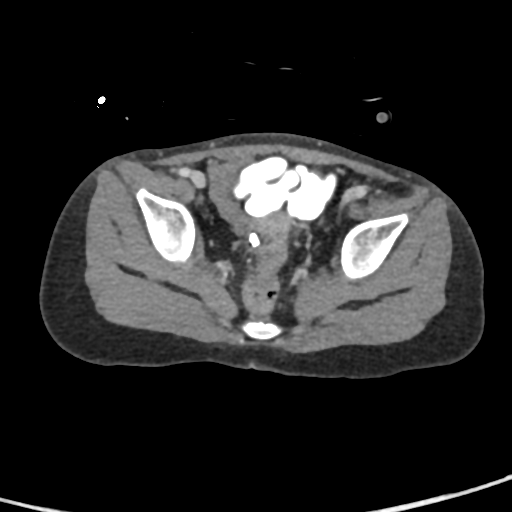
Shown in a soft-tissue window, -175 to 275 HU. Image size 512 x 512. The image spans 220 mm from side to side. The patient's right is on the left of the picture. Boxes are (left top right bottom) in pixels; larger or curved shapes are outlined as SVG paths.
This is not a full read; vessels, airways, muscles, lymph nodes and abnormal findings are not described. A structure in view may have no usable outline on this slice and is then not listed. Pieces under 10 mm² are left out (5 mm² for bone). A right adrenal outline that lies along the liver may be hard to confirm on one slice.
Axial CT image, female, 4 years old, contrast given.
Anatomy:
[{"structure": "urinary bladder", "location": ["outline M251 157L255 158V160L240 169L238 180L232 188L233 196L241 203L242 210L253 220V224L247 236L241 238L235 234L232 226L219 214L212 204L208 185V170L210 166L218 162Z"], "area": "3.9 cm²"},
{"structure": "large intestine", "location": ["outline M271 157H281L291 163L333 173L336 184L319 216L293 229L285 251L261 253L255 251L249 242L255 220L245 211L234 189L243 168Z"], "area": "11.7 cm²"},
{"structure": "rectum", "location": ["outline M282 253H286L287 256L278 273L280 286L277 301L271 316L267 319H248V311L241 300V290L244 280L254 270L260 254L272 255Z"], "area": "3.9 cm²"},
{"structure": "bones", "location": ["outline M142 188L155 196L181 204L191 216L194 225V242L190 254L184 261L166 259L156 249L136 197V194Z", "(243 322 279 338)", "outline M400 214L407 216V222L381 263L372 272L364 276L356 278L347 276L341 263V250L348 233L364 222Z"]},
{"structure": "skin surface", "location": ["outline M238 132H291L320 138L410 170L440 188L465 217L481 256L485 315L475 346L451 363L367 379L298 377L204 362L159 367L102 365L81 359L61 347L42 317L40 280L50 238L60 213L78 185L95 168L121 154L188 144Z"]}]